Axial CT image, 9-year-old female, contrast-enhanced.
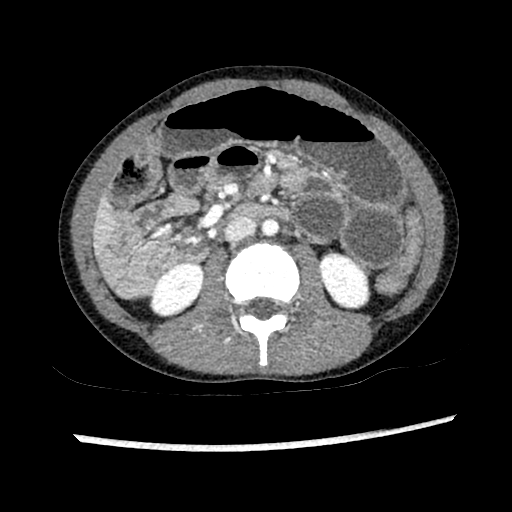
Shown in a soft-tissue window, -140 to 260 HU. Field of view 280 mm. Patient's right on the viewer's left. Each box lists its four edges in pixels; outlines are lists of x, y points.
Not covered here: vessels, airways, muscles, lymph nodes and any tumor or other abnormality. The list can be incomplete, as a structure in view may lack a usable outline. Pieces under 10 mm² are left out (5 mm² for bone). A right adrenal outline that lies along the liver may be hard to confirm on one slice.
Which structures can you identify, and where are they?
| Structure | Location |
|---|---|
| Spinal canal | left=244, top=296, right=281, bottom=321 |
| Liver | left=93, top=194, right=115, bottom=255 |
| Small intestine | outline (254, 84) (275, 86) (335, 106) (366, 124) (383, 139) (405, 171) (414, 198) (401, 210) (404, 240) (399, 256) (382, 269) (371, 271) (339, 242) (322, 245) (279, 219) (265, 217) (256, 220) (245, 214) (235, 214) (233, 209) (246, 195) (248, 185) (242, 180) (232, 181) (214, 190) (194, 214) (173, 217) (149, 234) (151, 238) (167, 242) (183, 252) (207, 244) (211, 253) (205, 260) (180, 261) (156, 278) (149, 296) (132, 301) (120, 299) (107, 285) (96, 258) (114, 233) (117, 210) (133, 210) (171, 192) (166, 179) (169, 163) (162, 157) (158, 138) (160, 122) (176, 108) |
| Large intestine | outline (147, 132) (153, 132) (157, 140) (162, 168) (161, 178) (153, 191) (135, 207) (118, 208) (110, 199) (107, 185) (124, 155); outline (408, 205) (417, 206) (423, 217) (424, 237) (421, 258) (412, 276) (399, 294) (392, 296) (383, 295) (375, 290) (374, 282) (377, 275) (391, 266) (402, 254) (406, 239) (403, 211) |
| Right kidney | left=151, top=262, right=202, bottom=316 |
| Left kidney | left=320, top=253, right=369, bottom=308 |
| Bones | outline (258, 243) (277, 245) (292, 258) (298, 272) (299, 283) (296, 292) (288, 302) (272, 297) (256, 296) (237, 303) (226, 286) (226, 272) (232, 260) (243, 249); outline (277, 314) (285, 316) (286, 321) (281, 330) (274, 330) (268, 336) (266, 350) (267, 363) (265, 365) (261, 365) (259, 362) (260, 349) (258, 340) (253, 333) (241, 328) (240, 317) (244, 315) (252, 315) (259, 320) (266, 320) (273, 315) |
| Skin surface | outline (244, 65) (310, 68) (329, 74) (368, 95) (402, 122) (428, 149) (442, 169) (453, 195) (458, 220) (457, 253) (451, 276) (438, 302) (395, 349) (371, 365) (342, 377) (310, 383) (264, 380) (196, 383) (165, 375) (132, 360) (112, 345) (84, 315) (64, 277) (58, 243) (60, 212) (68, 186) (90, 151) (127, 115) (168, 88) (203, 72) |